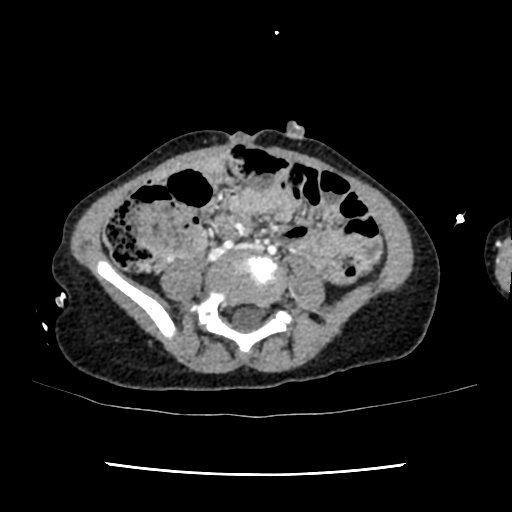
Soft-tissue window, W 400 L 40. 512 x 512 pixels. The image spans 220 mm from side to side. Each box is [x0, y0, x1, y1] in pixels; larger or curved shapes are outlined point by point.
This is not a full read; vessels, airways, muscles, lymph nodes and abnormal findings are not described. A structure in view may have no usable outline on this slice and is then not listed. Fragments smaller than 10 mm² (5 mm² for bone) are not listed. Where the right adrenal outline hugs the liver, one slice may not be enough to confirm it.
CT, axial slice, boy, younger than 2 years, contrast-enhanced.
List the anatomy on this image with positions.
Large bowel: outline 124,198 135,198 139,202 140,211 136,223 136,233 141,243 155,257 155,269 144,274 133,274 118,267 110,259 104,247 102,239 104,222 115,206; outline 348,257 354,258 364,264 368,268 369,272 352,282 347,282 343,280 339,275 338,265 340,261. The small bowel is at outline 237,143 249,144 315,168 333,170 349,180 379,225 383,240 379,263 370,267 357,257 347,255 336,265 338,277 347,284 328,283 306,257 275,244 272,235 278,225 271,216 261,214 255,227 237,221 234,229 239,237 234,239 222,239 216,223 212,219 207,221 204,225 208,237 205,254 179,257 158,273 155,253 142,242 137,232 141,203 129,194 158,173 223,154. Bone at outline 101,262 107,263 122,279 153,299 163,308 173,324 174,328 171,335 165,335 149,314 138,303 99,273 98,265; outline 212,294 219,294 222,297 217,306 217,314 220,320 236,332 243,334 254,332 263,327 280,312 284,312 289,317 289,321 283,330 267,335 253,343 247,350 243,350 233,339 209,330 200,320 197,308; [248, 257, 274, 282]. Body surface (skin) at outline 284,126 303,130 376,180 394,194 427,231 439,264 439,287 431,319 421,340 408,353 390,361 261,389 142,391 101,381 75,367 62,352 56,337 56,320 64,306 65,296 54,277 54,258 70,213 89,194 175,138 204,130 242,135; [486, 226, 510, 287].